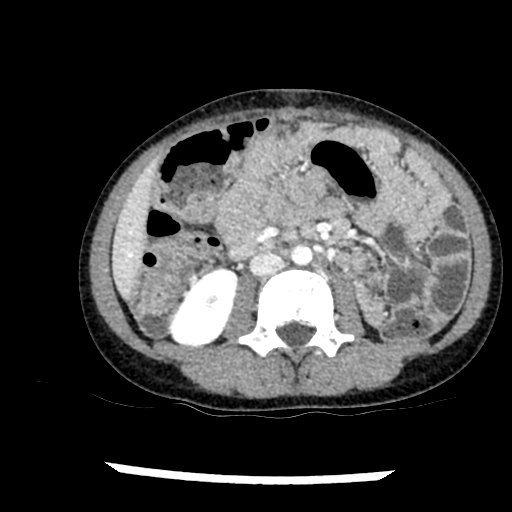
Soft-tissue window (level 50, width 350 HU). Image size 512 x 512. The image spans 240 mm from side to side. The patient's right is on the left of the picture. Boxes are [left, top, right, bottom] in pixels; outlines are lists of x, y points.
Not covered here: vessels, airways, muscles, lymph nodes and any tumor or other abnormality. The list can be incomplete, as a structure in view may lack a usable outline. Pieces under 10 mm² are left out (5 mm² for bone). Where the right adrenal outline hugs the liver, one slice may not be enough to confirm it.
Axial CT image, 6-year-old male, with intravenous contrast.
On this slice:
Liver: outline 157,153 159,153 159,158 153,175 143,224 144,247 137,275 128,298 125,299 118,289 113,271 113,241 116,225 132,185 145,165; 7.0 cm². Small intestine: outline 282,120 382,127 414,148 435,168 461,206 470,233 471,265 467,291 462,306 452,318 446,321 438,313 423,310 413,303 402,303 390,308 389,318 381,326 371,326 362,315 350,276 334,263 338,248 330,243 309,241 265,249 241,261 228,257 226,243 214,224 218,200 233,183 256,138; 74.7 cm². Large intestine: outline 259,115 273,116 271,127 255,137 243,154 231,183 215,202 211,222 224,243 223,254 202,275 187,279 168,334 153,339 141,331 126,302 140,271 146,246 145,220 160,156 166,147 186,134; [379, 305, 443, 342]; 35.6 cm². The right kidney is at outline 215,269 230,270 237,278 231,309 225,325 218,336 210,342 200,345 183,345 177,342 171,334 174,316 192,286 205,274; 7.7 cm². Bones at outline 290,270 305,270 325,277 333,302 335,328 352,337 342,342 333,355 310,343 316,329 309,322 300,319 290,319 280,324 276,333 283,345 265,354 260,354 240,341 257,324 258,303 263,288 278,274. Skin surface: outline 267,88 338,92 385,108 443,144 462,163 481,190 493,215 501,246 499,305 491,329 474,357 437,387 402,401 369,407 249,413 221,411 178,403 138,387 118,373 94,343 82,311 78,265 86,224 108,179 131,152 171,122 224,96.